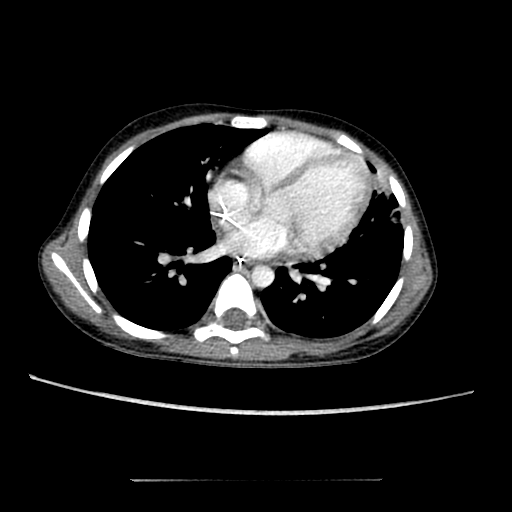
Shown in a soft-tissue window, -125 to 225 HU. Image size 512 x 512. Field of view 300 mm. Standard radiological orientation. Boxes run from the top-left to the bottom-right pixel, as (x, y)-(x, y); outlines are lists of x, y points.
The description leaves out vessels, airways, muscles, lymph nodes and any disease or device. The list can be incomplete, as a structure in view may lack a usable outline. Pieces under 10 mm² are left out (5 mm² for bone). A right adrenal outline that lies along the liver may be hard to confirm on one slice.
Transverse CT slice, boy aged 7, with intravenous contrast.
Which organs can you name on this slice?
Spinal canal, right lung, left lung, heart and esophagus.
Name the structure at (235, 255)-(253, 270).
Esophagus.
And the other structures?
Spinal canal: outline (231, 308) (237, 308) (243, 311) (248, 317) (248, 323) (238, 330) (230, 329) (222, 321) (222, 314) (226, 310)
Right lung: outline (198, 124) (261, 130) (262, 134) (209, 168) (205, 174) (209, 222) (215, 235) (212, 244) (197, 251) (189, 245) (181, 254) (161, 249) (155, 258) (158, 264) (167, 268) (167, 277) (175, 277) (181, 286) (188, 281) (178, 271) (180, 263) (184, 266) (207, 264) (225, 256) (231, 261) (231, 268) (196, 321) (173, 329) (154, 329) (121, 314) (100, 286) (88, 254) (92, 210) (106, 181) (136, 149) (162, 134) with a hole (188, 194) (192, 199) (189, 210) (181, 203) (183, 196)
Left lung: outline (380, 196) (387, 200) (392, 197) (397, 203) (389, 217) (403, 231) (403, 247) (397, 277) (373, 314) (353, 329) (329, 337) (310, 337) (276, 325) (260, 297) (274, 281) (277, 270) (283, 268) (298, 285) (308, 280) (324, 292) (333, 280) (321, 273) (302, 271) (298, 265) (318, 262) (319, 269) (324, 270) (327, 267) (324, 259) (348, 242) (370, 202) with a hole (301, 291) (306, 298) (294, 303) (292, 300)
Heart: outline (280, 130) (312, 134) (353, 152) (366, 163) (371, 177) (369, 201) (347, 238) (316, 259) (288, 264) (270, 263) (223, 246) (214, 231) (208, 206) (209, 190) (224, 169) (259, 138)
Bones: outline (53, 253) (57, 254) (63, 260) (80, 287) (100, 309) (100, 311) (97, 312) (90, 305) (73, 282) (54, 263) (52, 258); (78, 209)-(90, 240); (83, 260)-(96, 291); outline (128, 148) (131, 148) (130, 152) (114, 170) (103, 181) (101, 181) (101, 177) (105, 169) (115, 158); outline (115, 316) (119, 316) (138, 326) (158, 332) (163, 336) (159, 338) (142, 338) (132, 335) (124, 330) (116, 322) (114, 318); outline (214, 323) (223, 328) (233, 331) (257, 328) (263, 333) (263, 335) (249, 337) (237, 343) (233, 343) (218, 335) (212, 335) (201, 341) (196, 338) (196, 330) (204, 328); outline (234, 274) (240, 274) (243, 276) (245, 283) (250, 287) (251, 295) (255, 306) (255, 312) (251, 316) (241, 308) (236, 306) (226, 309) (219, 316) (216, 315) (215, 306) (220, 288) (224, 281); outline (236, 117) (262, 118) (265, 121) (265, 124) (261, 127) (239, 127) (232, 124) (232, 121); (338, 135)-(361, 152); outline (400, 279) (402, 280) (402, 284) (393, 303) (387, 311) (376, 322) (374, 322) (374, 318) (377, 311) (393, 287); (390, 177)-(405, 206); (404, 226)-(412, 259)
Skin surface: outline (188, 103) (320, 112) (357, 126) (392, 154) (417, 198) (437, 265) (435, 286) (427, 304) (398, 339) (382, 351) (352, 363) (316, 367) (223, 367) (125, 353) (91, 339) (62, 314) (40, 277) (38, 255) (42, 244) (61, 218) (97, 154) (118, 131) (150, 112)